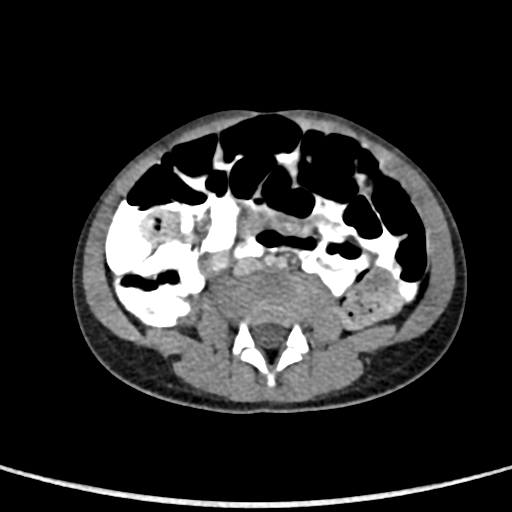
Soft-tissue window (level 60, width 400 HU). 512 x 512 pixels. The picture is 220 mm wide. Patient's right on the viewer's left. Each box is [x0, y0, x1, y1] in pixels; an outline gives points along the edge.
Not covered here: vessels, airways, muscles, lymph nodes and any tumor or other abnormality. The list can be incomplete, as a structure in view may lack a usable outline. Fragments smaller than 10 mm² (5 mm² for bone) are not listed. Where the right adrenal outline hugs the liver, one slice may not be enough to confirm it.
CT, axial slice, female, 3 years old, with contrast.
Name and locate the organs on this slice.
- Small intestine: outline 262,113 280,114 357,138 404,187 423,219 430,254 429,269 419,293 407,305 404,305 395,277 383,267 370,266 361,270 336,298 318,276 303,270 291,255 285,253 241,257 215,274 198,294 186,287 180,266 173,260 149,273 135,269 110,271 105,255 110,223 131,185 153,161 178,142 with a hole 157,207 174,209 182,219 181,233 160,246 149,244 137,229 141,217
- Large intestine: outline 169,262 174,262 178,266 183,285 190,296 190,308 171,326 160,327 144,323 120,303 114,292 113,280 117,274 130,271 148,275; [138, 208, 181, 244]; outline 374,267 385,270 394,278 402,298 401,311 396,318 390,321 357,331 348,331 343,327 339,318 340,298 363,271
- Right kidney: [187, 315, 195, 323]
- Bones: outline 242,327 245,327 247,329 255,348 261,355 265,363 265,370 263,371 253,364 244,360 235,351 234,344 236,337; outline 295,328 299,329 302,333 305,339 306,349 298,360 281,368 279,366 280,358 286,348 288,338
- Skin surface: outline 286,108 330,114 384,140 412,160 433,183 453,217 465,256 467,288 455,336 445,352 410,383 375,399 335,409 296,413 222,413 172,403 135,389 113,375 96,358 84,338 74,307 74,256 92,207 125,166 147,148 193,120 221,112